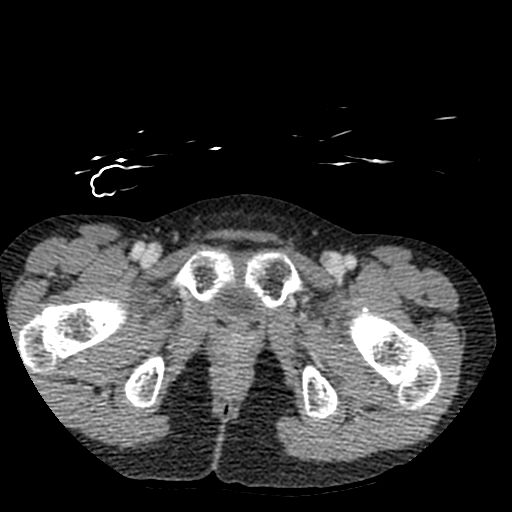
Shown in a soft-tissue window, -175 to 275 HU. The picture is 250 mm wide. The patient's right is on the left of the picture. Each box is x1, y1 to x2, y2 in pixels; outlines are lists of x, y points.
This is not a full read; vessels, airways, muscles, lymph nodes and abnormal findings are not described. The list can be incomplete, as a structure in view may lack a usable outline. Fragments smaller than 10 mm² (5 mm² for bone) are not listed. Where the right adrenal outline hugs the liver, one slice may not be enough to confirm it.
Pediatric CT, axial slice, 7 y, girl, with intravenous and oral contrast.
Outlined structures:
[{"structure": "right proximal femur", "location": ["outline [99, 299, 113, 301, 120, 314, 118, 323, 106, 336, 66, 356, 58, 356, 49, 368, 35, 369, 27, 364, 20, 346, 20, 335, 27, 323, 41, 310]"]},
{"structure": "left proximal femur", "location": ["outline [363, 315, 382, 318, 428, 349, 440, 375, 439, 384, 430, 398, 416, 406, 400, 403, 397, 387, 364, 358, 350, 333, 351, 323]"]},
{"structure": "other bones", "location": ["x1=125 y1=358 x2=164 y2=407", "x1=176 y1=251 x2=233 y2=300", "x1=246 y1=253 x2=299 y2=306", "x1=302 y1=367 x2=337 y2=418"]},
{"structure": "skin surface", "location": ["outline [232, 194, 278, 198, 349, 230, 427, 242, 455, 257, 477, 280, 494, 323, 491, 353, 462, 406, 439, 434, 414, 456, 368, 479, 321, 488, 259, 488, 212, 478, 185, 482, 144, 480, 122, 473, 97, 456, 74, 436, 48, 405, 22, 360, 1, 301, 1, 248, 34, 224, 55, 216, 108, 214, 149, 219, 200, 200]"]}]